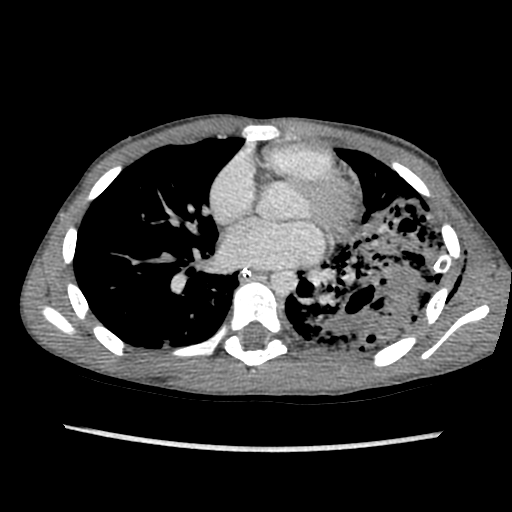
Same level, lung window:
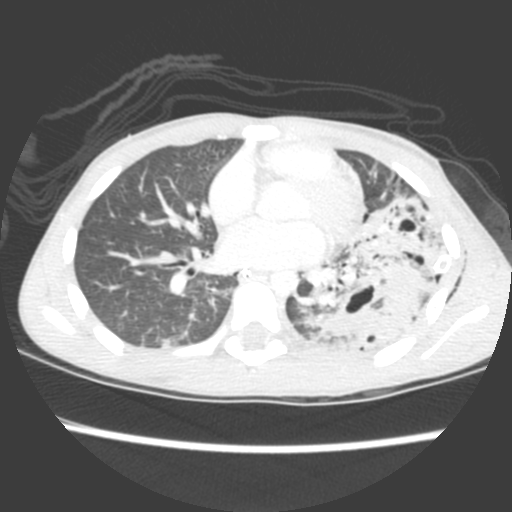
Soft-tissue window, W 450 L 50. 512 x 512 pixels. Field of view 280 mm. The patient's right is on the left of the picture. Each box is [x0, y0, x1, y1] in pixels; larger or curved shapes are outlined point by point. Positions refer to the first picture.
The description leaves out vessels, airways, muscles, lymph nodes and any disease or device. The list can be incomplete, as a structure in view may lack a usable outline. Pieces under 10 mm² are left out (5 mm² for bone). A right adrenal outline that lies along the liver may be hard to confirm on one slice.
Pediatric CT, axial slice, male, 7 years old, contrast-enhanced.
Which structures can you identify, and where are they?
Spinal canal: [241, 324, 267, 348]
Right lung: outline 230,136 243,139 243,144 217,173 209,188 208,202 201,206 201,214 210,216 217,228 214,250 208,257 203,257 194,247 191,251 193,259 189,263 196,271 208,274 236,273 238,284 233,290 227,314 217,330 198,343 173,346 165,341 157,349 126,343 95,316 74,275 78,228 84,214 92,201 126,166 148,152 168,144 193,144 205,138 225,139 with a hole 164,203 183,220 195,220 199,233 193,234 182,223 178,227 173,226 164,211 with a hole 164,251 170,253 174,260 160,264 149,261 with a hole 182,269 188,278 182,292 175,294 169,283
Left lung: outline 337,146 357,148 383,160 427,200 430,220 441,237 441,245 427,254 427,260 431,269 441,277 438,283 429,283 407,265 385,266 377,278 383,280 383,306 355,315 351,324 356,341 347,349 329,351 303,342 290,328 283,309 286,297 298,282 298,272 302,271 315,286 326,284 334,277 333,272 322,264 334,247 349,240 355,230 360,197 358,181 355,174 336,157 334,148; [420, 294, 428, 304]
Heart: outline 285,138 313,142 335,155 345,166 354,190 354,212 345,235 322,261 306,268 266,268 244,261 220,237 210,208 214,181 236,153 259,142
Esophagus: [238, 267, 258, 281]
Skeleton: outline 47,307 52,308 64,317 71,326 72,330 69,332 64,332 49,321 43,312; [62, 228, 76, 262]; [68, 284, 87, 318]; outline 116,167 120,168 116,176 99,194 89,199 88,196 96,182 106,172; outline 98,326 105,328 121,341 122,346 120,355 109,350 95,336 94,329; outline 224,327 225,331 223,335 210,353 199,353 195,355 179,355 176,353 178,350 182,348 207,342; outline 232,336 235,336 239,340 241,349 245,352 249,350 264,350 268,344 274,340 279,340 285,346 286,350 284,353 267,359 261,364 248,365 242,360 230,354 226,350 225,342; [231, 282, 280, 332]; [244, 125, 278, 144]; outline 410,337 414,339 414,343 401,357 384,366 376,365 376,356 380,351 401,339; outline 395,163 398,163 406,167 415,174 423,182 429,194 426,195 421,193 401,176 393,167; outline 483,305 486,305 488,307 488,312 484,317 475,321 469,321 462,324 454,330 429,356 424,359 422,357 422,354 436,344 459,318; outline 444,288 447,292 444,305 437,318 432,323 430,323 426,312 427,305 433,296; [442, 225, 459, 257]
Outer skin contour: outline 208,114 302,117 342,122 392,134 431,156 510,261 510,301 490,352 467,367 436,377 347,395 301,397 211,396 161,389 89,371 42,348 22,321 22,285 50,224 80,178 102,153 125,138 168,122